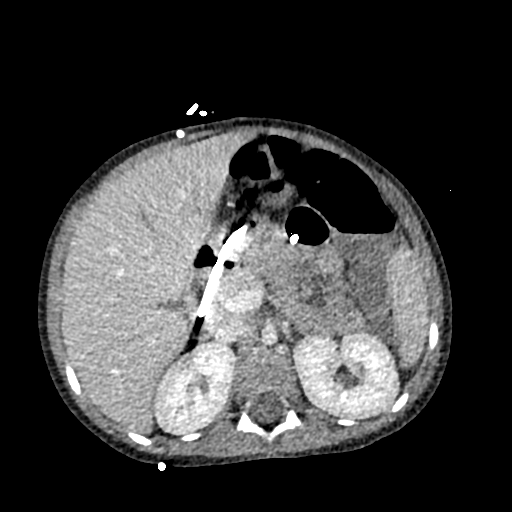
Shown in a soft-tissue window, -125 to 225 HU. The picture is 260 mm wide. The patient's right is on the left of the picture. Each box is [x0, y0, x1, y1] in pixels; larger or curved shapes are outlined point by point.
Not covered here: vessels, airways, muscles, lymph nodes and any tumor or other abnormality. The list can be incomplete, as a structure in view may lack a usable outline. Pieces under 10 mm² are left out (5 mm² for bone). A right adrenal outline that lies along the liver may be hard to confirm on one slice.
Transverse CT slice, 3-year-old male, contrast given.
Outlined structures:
- Spinal canal: outline 262,391 272,391 276,393 281,398 284,405 283,413 279,420 268,425 258,423 249,413 249,408 253,397 257,393
- Liver: outline 246,128 254,128 257,133 241,143 227,163 211,221 190,259 187,291 178,297 163,297 152,303 155,310 180,313 185,320 186,335 179,351 153,386 151,431 138,433 110,418 96,405 68,355 63,323 63,280 76,227 92,200 126,169 165,152
- Gallbladder: outline 182,297 185,298 188,302 188,308 186,311 160,310 156,309 153,305 154,302 161,299 177,299
- Spleen: outline 402,232 411,242 421,262 431,302 425,347 416,363 407,370 402,369 398,361 398,328 390,283 390,261 398,236
- Stomach: outline 251,208 255,208 261,213 263,224 247,253 242,258 236,259 218,249 214,245 212,237 216,231 230,219 244,210
- Pancreas: outline 245,267 251,268 257,273 263,283 263,287 246,289 229,296 225,300 223,306 229,312 244,314 247,318 245,321 239,323 227,326 218,326 216,325 211,314 211,303 218,283 224,273 234,272
- Duodenum: outline 206,236 210,238 212,245 217,250 237,260 241,266 235,270 224,271 216,284 209,304 209,313 214,326 212,338 180,354 188,332 185,314 190,305 187,293 190,289 192,257 196,248
- Small intestine: outline 299,205 314,210 329,226 333,241 346,262 351,294 365,316 364,331 341,338 297,332 281,314 259,273 242,264 265,224 283,217 291,207
- Large intestine: outline 261,134 293,136 337,152 361,166 381,189 397,220 396,240 388,265 397,334 395,353 367,330 366,314 353,295 348,263 324,217 304,203 277,210 260,208 246,200 226,177 226,169 238,147
- Right kidney: outline 213,341 224,344 233,352 232,379 225,404 209,424 199,429 183,434 164,430 153,416 156,383 178,357 201,344
- Left kidney: outline 357,333 370,334 383,343 393,359 399,384 391,406 366,419 340,417 311,402 302,387 293,356 295,344 308,336 325,336 338,343
- Bones: [66, 366, 80, 393]; [129, 432, 150, 445]; [182, 433, 199, 440]; [237, 413, 264, 434]; outline 290,411 293,411 299,420 300,424 292,428 285,429 269,439 270,434 277,426 282,424 286,420 288,412; [339, 419, 353, 425]; [392, 393, 407, 411]; [429, 323, 437, 347]
- Skin surface: outline 241,116 288,120 324,130 370,157 406,188 435,236 447,271 452,312 447,363 431,398 414,418 397,431 358,449 194,467 145,463 117,451 86,428 67,407 52,381 38,331 38,285 44,252 56,220 71,195 111,156 140,140 198,120